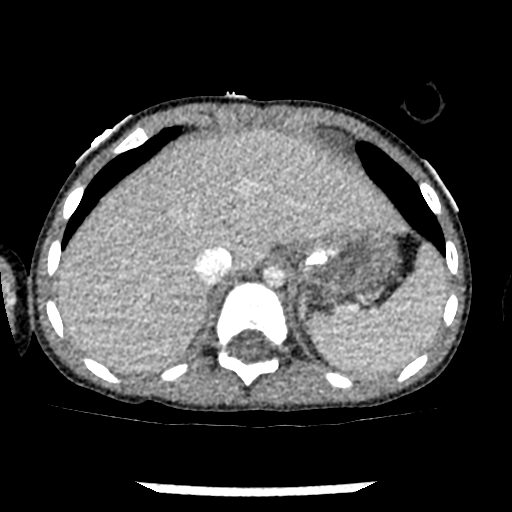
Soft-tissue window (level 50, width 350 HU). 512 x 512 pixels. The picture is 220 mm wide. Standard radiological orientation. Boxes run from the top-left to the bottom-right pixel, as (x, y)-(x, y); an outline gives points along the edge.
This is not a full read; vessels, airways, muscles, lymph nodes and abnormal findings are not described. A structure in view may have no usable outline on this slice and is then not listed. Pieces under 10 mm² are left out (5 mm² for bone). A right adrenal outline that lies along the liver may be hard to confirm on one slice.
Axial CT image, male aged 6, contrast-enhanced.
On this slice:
Liver at outline (254, 130) (291, 137) (309, 146) (339, 170) (364, 177) (409, 231) (399, 234) (376, 227) (362, 227) (300, 242) (277, 244) (256, 263) (242, 268) (235, 266) (227, 249) (219, 246) (208, 248) (194, 261) (195, 275) (208, 291) (205, 313) (193, 337) (179, 354) (160, 367) (135, 373) (117, 371) (89, 357) (66, 328) (58, 293) (65, 254) (80, 227) (114, 189) (162, 153) (189, 142). The right lung is at outline (166, 128) (174, 128) (176, 129) (176, 133) (168, 138) (143, 162) (119, 178) (96, 201) (69, 238) (65, 240) (68, 223) (94, 177) (116, 157) (129, 150) (138, 148). Spinal canal at (232, 329)-(269, 363). The stomach is at outline (362, 229) (385, 232) (395, 240) (398, 247) (392, 268) (373, 283) (349, 290) (328, 289) (307, 279) (294, 265) (294, 252) (301, 246) (343, 232). Left adrenal gland at (297, 288)-(306, 322). Spleen: outline (424, 243) (438, 256) (446, 278) (441, 321) (428, 345) (412, 360) (388, 373) (349, 373) (328, 362) (309, 335) (310, 316) (315, 312) (362, 312) (377, 307) (405, 281) (415, 265) (418, 248). Heart at (311, 133)-(359, 170). Left lung: outline (361, 142) (370, 144) (380, 150) (417, 185) (443, 235) (443, 251) (411, 224) (390, 196) (372, 178) (357, 151) (357, 145). The bones are at (46, 301)-(62, 336); (47, 241)-(60, 274); (63, 187)-(82, 218); (84, 359)-(117, 382); (114, 128)-(147, 152); (162, 364)-(186, 380); outline (246, 283) (262, 285) (277, 297) (286, 329) (285, 337) (280, 343) (277, 344) (272, 341) (261, 330) (249, 327) (233, 335) (225, 344) (220, 342) (217, 326) (226, 299) (237, 286); outline (222, 352) (224, 352) (228, 357) (233, 357) (246, 365) (275, 359) (277, 360) (278, 366) (272, 372) (263, 372) (258, 374) (248, 384) (246, 384) (235, 371) (226, 368) (220, 364) (219, 355); (326, 373)-(350, 388); (398, 355)-(427, 381); (420, 183)-(440, 213); (443, 295)-(457, 325); (446, 241)-(458, 273). The skin surface is at outline (213, 94) (236, 94) (267, 101) (312, 100) (340, 106) (388, 130) (428, 164) (445, 196) (455, 207) (471, 268) (471, 301) (465, 328) (451, 359) (434, 379) (408, 395) (373, 407) (321, 408) (288, 413) (268, 410) (203, 413) (148, 402) (126, 403) (101, 395) (70, 380) (43, 353) (16, 336) (1, 309) (4, 305) (0, 282) (1, 246) (24, 252) (34, 244) (54, 201) (79, 160) (126, 118) (170, 100).